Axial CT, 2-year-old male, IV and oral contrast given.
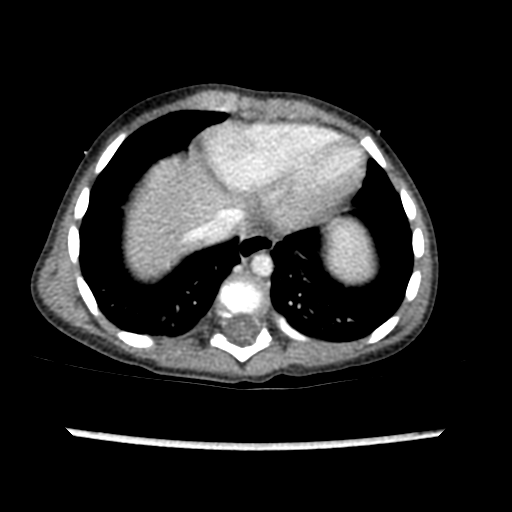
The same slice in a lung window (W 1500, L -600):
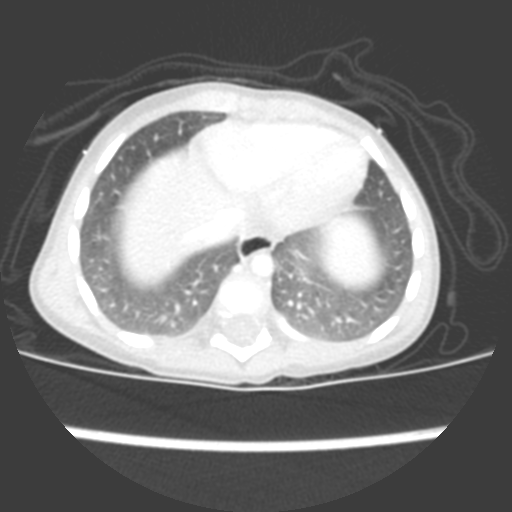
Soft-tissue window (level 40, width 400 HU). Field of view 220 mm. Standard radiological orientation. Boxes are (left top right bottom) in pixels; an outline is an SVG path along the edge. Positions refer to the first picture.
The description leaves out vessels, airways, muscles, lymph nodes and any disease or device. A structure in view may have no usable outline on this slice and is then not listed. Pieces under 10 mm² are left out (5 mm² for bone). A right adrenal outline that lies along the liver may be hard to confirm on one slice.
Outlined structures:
- Spinal canal: outline M239 315L249 317L257 326V332L254 337L250 341L243 343L233 341L227 334V326L232 319Z
- Right lung: outline M184 110L220 112L225 117L198 132L183 149L153 162L133 185L121 206L119 246L123 266L135 282L152 285L195 252L232 240L242 247V252L239 261L219 285L207 311L190 328L176 334L129 331L103 313L84 278L80 266V227L92 187L122 143L149 122Z
- Left lung: outline M370 161L385 173L399 197L411 234V272L399 304L385 320L359 337L339 339L332 337L323 325L304 313V304L299 299L286 302L294 310L290 316L274 306L272 276L280 266L272 252L277 244L291 240L293 273L306 284H312V275L319 271L331 283L345 290L356 292L372 286L380 278L386 262L374 232L355 204Z
- Heart: outline M236 123L303 124L326 128L347 137L359 148L363 158L357 187L310 225L281 232L256 196L232 193L206 164L202 152L203 138L214 130Z
- Esophagus: outline M254 232H265L270 234L274 239L273 247L269 251L258 253L244 261L239 254V242L245 235Z
- Liver: outline M184 153L198 154L216 181L229 194L244 198L246 206L225 207L211 220L188 230L180 239L189 249L186 254L161 277L145 281L133 273L124 256L126 209L139 183L158 163Z
- Spleen: outline M338 217L347 218L358 223L367 236L373 255L374 270L363 279L344 281L338 278L328 266L326 228Z
- Bones: (68 226 78 262); (74 188 88 218); (77 277 97 314); outline M122 134L124 135L123 139L106 164L97 172L96 166L102 154L107 147Z; (118 332 152 347); outline M264 328L271 338L268 344L243 361L239 360L228 351L212 345L211 343L213 337L216 334H220L228 342L238 347L243 348L246 346H251L256 341L258 335Z; outline M235 282L250 284L259 292L260 299L258 305L251 311L232 312L222 302L220 298L222 288L230 283Z; (222 312 230 317); (280 319 304 339); (361 136 385 166); (369 316 398 342); (401 189 416 219); (406 271 420 300); (413 228 424 257)
- Skin surface: outline M211 83L287 91L318 98L359 117L387 143L423 202L437 253V286L431 312L419 333L403 348L383 359L340 371L256 383H219L161 375L114 360L66 335L42 314L32 292L33 272L66 190L90 147L111 123L135 105L166 92Z